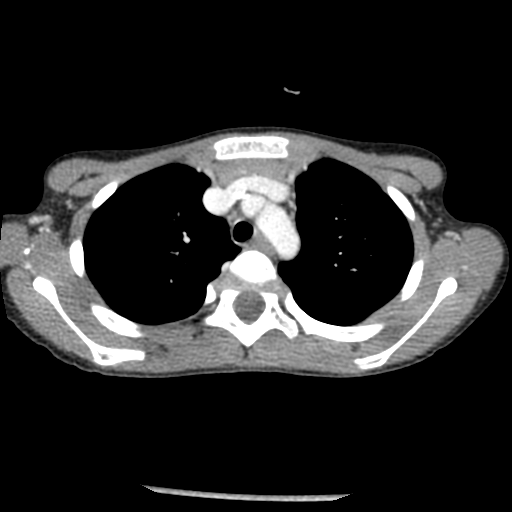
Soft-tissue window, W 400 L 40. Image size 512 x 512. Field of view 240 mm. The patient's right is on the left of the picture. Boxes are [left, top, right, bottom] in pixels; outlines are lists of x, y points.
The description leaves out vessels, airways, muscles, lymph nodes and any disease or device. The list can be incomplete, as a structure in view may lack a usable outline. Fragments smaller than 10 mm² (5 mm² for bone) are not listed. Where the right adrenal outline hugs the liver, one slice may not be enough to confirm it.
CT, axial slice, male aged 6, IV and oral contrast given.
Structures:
Vertebral canal at [233, 289, 263, 322]. The right lung is at outline 168,164 188,166 209,179 201,195 201,203 210,214 226,222 229,236 239,250 233,258 221,264 217,276 206,285 205,297 196,311 173,321 142,323 113,309 91,281 84,262 84,233 94,212 121,186; area 37.9 cm². Left lung: outline 323,158 347,164 372,179 404,216 413,242 411,264 397,293 362,320 348,325 327,323 309,315 296,302 278,272 279,264 292,260 301,248 296,225 296,179 312,163; area 34.8 cm². Thymus at [218, 158, 285, 185]; area 2.6 cm². Esophagus: [246, 235, 275, 256]. Bone at outline 39,276 51,282 55,289 61,308 74,325 86,337 96,344 107,348 139,350 143,352 143,358 124,360 107,365 96,362 87,344 67,323 53,304 46,297 34,289 33,282; [69, 240, 83, 276]; [92, 181, 117, 207]; outline 94,305 104,307 133,323 136,326 135,329 140,335 127,336 119,334 109,329 101,323 93,313 92,306; [206, 285, 215, 303]; outline 225,289 233,289 238,292 232,302 232,308 237,317 248,325 253,323 265,309 266,303 261,292 274,293 277,296 277,304 281,311 295,322 297,328 296,334 289,337 282,330 275,327 268,329 254,342 246,345 227,329 207,323 206,319 215,312 220,302 220,295; [214, 136, 288, 159]; [230, 250, 275, 284]; outline 289,293 294,302 302,311 319,322 340,327 355,327 370,324 380,324 382,326 372,336 361,341 337,341 317,334 307,333 286,307 285,300; outline 448,277 452,277 456,281 457,285 454,292 442,299 426,320 395,349 381,365 362,368 355,362 356,359 365,358 368,356 378,354 390,348 398,342 424,316 433,303 441,283; [387, 186, 414, 219]; outline 419,260 423,262 422,273 419,283 415,291 407,299 403,300 402,290 412,266. The body surface (skin) is at outline 244,126 290,127 352,140 408,144 430,152 443,166 445,200 450,210 460,218 492,228 510,245 510,276 488,307 446,346 407,367 359,377 269,372 167,378 111,376 86,371 60,360 18,329 1,302 1,219 22,212 36,202 44,175 55,160 82,150 158,146 219,129.